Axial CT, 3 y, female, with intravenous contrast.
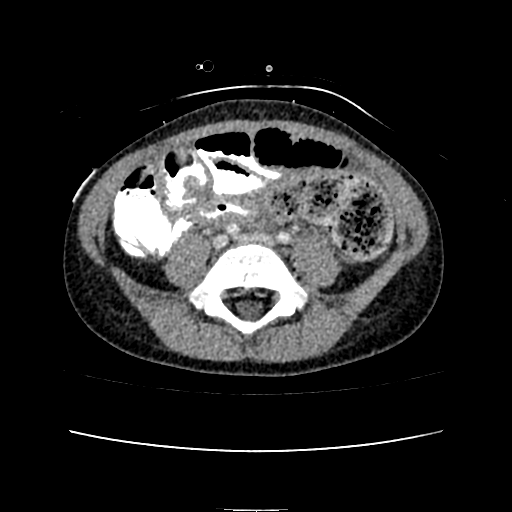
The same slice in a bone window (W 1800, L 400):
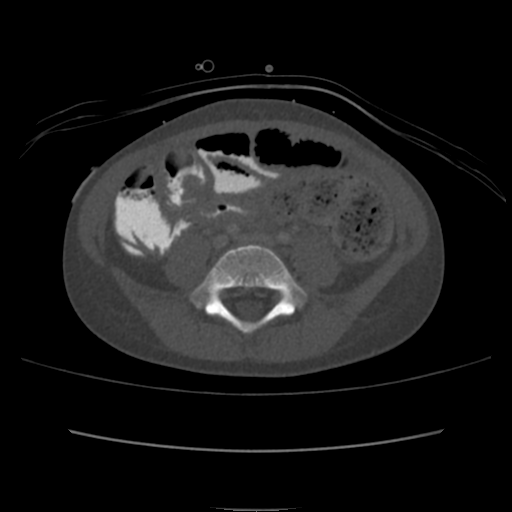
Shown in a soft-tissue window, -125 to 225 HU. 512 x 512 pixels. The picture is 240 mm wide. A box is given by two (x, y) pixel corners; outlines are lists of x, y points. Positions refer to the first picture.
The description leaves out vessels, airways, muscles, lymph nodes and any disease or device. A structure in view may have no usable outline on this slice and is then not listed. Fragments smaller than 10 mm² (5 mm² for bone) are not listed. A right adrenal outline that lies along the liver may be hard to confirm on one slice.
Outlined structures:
[{"structure": "large bowel", "location": ["outline (145, 160) (151, 160) (155, 165) (156, 197) (169, 221) (185, 217) (190, 222) (189, 227) (175, 240) (165, 255) (148, 258) (128, 254) (120, 245) (113, 224) (116, 192) (127, 174)", "outline (324, 171) (360, 174) (373, 180) (386, 193) (392, 209) (393, 229) (387, 248) (377, 257) (363, 262) (348, 261) (321, 224) (304, 218) (278, 218) (268, 211) (267, 196) (279, 182)"]},
{"structure": "small bowel", "location": ["outline (264, 125) (278, 126) (329, 142) (348, 154) (351, 165) (298, 173) (278, 180) (267, 191) (264, 216) (257, 221) (216, 221) (195, 227) (185, 215) (171, 220) (158, 197) (158, 156) (172, 146) (207, 134)"]},
{"structure": "bone", "location": ["outline (249, 245) (272, 251) (294, 281) (307, 291) (307, 300) (290, 315) (279, 315) (245, 333) (222, 317) (209, 315) (202, 307) (197, 307) (191, 295) (228, 250) with a hole (238, 285) (275, 289) (280, 293) (280, 299) (259, 321) (244, 322) (235, 317) (219, 297) (223, 289)"]},
{"structure": "body surface (skin)", "location": ["outline (247, 96) (292, 100) (341, 120) (401, 164) (429, 198) (441, 231) (441, 284) (427, 317) (396, 346) (362, 360) (301, 375) (218, 375) (179, 369) (130, 355) (98, 336) (76, 311) (64, 277) (64, 241) (72, 203) (84, 180) (98, 166) (158, 126) (210, 102)"]}]